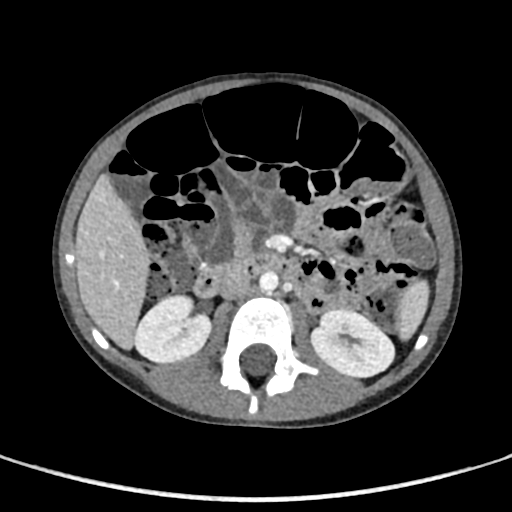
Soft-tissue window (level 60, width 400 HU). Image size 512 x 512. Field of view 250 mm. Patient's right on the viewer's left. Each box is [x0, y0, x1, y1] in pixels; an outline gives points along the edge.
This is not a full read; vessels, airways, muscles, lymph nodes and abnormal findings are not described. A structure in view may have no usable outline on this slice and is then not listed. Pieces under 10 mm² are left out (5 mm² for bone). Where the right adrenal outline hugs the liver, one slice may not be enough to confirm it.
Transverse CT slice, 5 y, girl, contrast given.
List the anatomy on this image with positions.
| Label | Position |
|---|---|
| Spinal canal | [242, 343, 272, 376] |
| Liver | outline 102,174 135,221 146,259 145,286 129,349 118,346 97,325 84,306 79,288 76,259 78,223 88,196; 20.5 cm² |
| Spleen | [398, 280, 429, 341]; 3.0 cm² |
| Duodenum | outline 263,253 273,253 283,260 294,260 297,263 295,273 290,278 283,277 273,268 266,269 255,277 249,277 241,273 228,273 222,277 216,293 212,296 199,297 194,293 194,285 205,268 218,266 230,261 247,259; 4.6 cm² |
| Small intestine | outline 121,148 123,148 149,175 149,192 140,205 139,223 128,205 115,191 108,178 108,164 113,154; outline 226,157 243,157 268,165 293,165 310,172 329,170 337,187 345,194 359,196 363,200 391,197 421,208 426,217 425,227 436,249 435,262 429,269 420,271 414,280 396,273 363,275 356,284 358,305 355,309 336,307 320,313 306,310 293,285 300,258 322,258 325,255 318,247 275,233 265,240 262,251 244,258 209,264 204,257 215,244 220,228 216,202 226,193 218,164; [406, 169, 414, 183]; 52.4 cm² |
| Large intestine | outline 268,81 291,82 329,93 344,101 361,124 371,120 388,128 397,139 397,149 407,160 404,184 391,194 347,193 340,188 331,169 310,170 292,163 274,164 242,155 225,155 215,164 224,188 223,195 214,201 218,217 217,234 203,254 192,285 158,301 148,301 149,261 141,235 141,221 142,206 151,194 151,175 126,149 126,135 142,120 168,108 197,101 221,90; [358, 275, 408, 334]; 71.2 cm² |
| Right kidney | outline 180,295 188,296 192,300 191,310 182,321 187,323 197,315 205,314 210,322 207,337 203,345 187,357 169,362 149,359 139,352 134,342 138,325 154,307 169,298; 8.6 cm² |
| Left kidney | outline 335,309 350,310 359,314 391,341 394,356 385,369 373,375 357,377 334,369 318,356 311,341 312,330 319,325 324,313; 9.9 cm² |
| Bones | [66, 254, 74, 263]; [92, 329, 108, 348]; outline 260,297 269,298 288,308 286,312 290,316 290,345 296,354 295,358 317,370 315,374 299,372 289,390 273,395 268,394 266,386 276,374 274,368 277,354 267,343 251,343 239,354 239,373 247,382 248,393 239,389 229,389 220,381 223,373 222,358 228,346 234,317 245,303; [249, 396, 257, 413]; [416, 335, 427, 348] |
| Skin surface | outline 228,75 308,78 340,86 374,100 414,137 449,195 459,230 462,260 459,304 449,336 434,362 413,386 389,403 359,417 322,427 288,429 218,425 180,417 146,401 103,371 76,340 60,308 52,271 54,227 66,188 87,152 110,129 156,98 188,84 |